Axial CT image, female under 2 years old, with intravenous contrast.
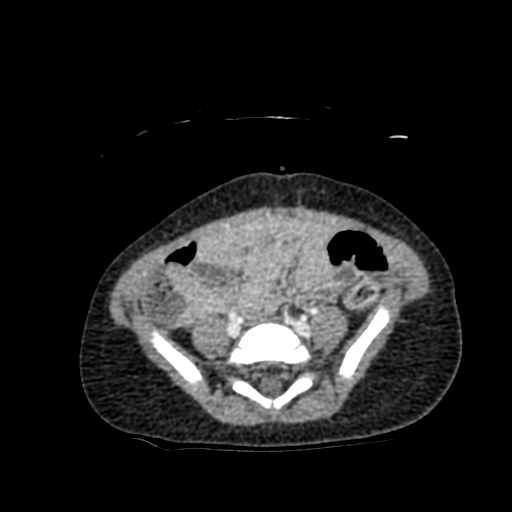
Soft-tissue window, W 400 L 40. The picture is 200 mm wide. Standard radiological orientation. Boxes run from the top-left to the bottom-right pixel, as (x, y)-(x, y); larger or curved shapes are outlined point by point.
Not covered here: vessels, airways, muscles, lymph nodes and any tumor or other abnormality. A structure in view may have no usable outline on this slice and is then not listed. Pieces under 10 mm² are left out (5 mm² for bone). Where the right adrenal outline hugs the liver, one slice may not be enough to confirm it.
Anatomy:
- Large intestine: outline (193, 239) (197, 242) (197, 253) (192, 264) (187, 268) (166, 266) (167, 275) (189, 296) (192, 303) (191, 316) (181, 328) (165, 328) (152, 321) (144, 312) (141, 304) (142, 287) (149, 271) (155, 264) (174, 249); outline (345, 228) (361, 228) (371, 233) (386, 250) (390, 259) (389, 281) (383, 287) (379, 300) (362, 310) (348, 309) (345, 303) (346, 292) (358, 280) (357, 272) (351, 267) (332, 265) (325, 255) (328, 238) (338, 230)
- Small intestine: outline (267, 214) (285, 215) (332, 227) (322, 244) (323, 258) (332, 268) (353, 271) (354, 281) (341, 291) (336, 302) (326, 301) (312, 307) (286, 302) (275, 314) (258, 321) (250, 321) (235, 310) (194, 319) (194, 300) (173, 279) (169, 269) (189, 270) (198, 258) (202, 237)
- Bones: outline (154, 332) (157, 333) (173, 348) (187, 358) (199, 372) (201, 378) (195, 382) (190, 382) (187, 380) (155, 347) (152, 341) (154, 337); outline (268, 323) (278, 324) (286, 328) (299, 341) (299, 344) (306, 349) (308, 357) (303, 361) (295, 363) (282, 360) (259, 360) (250, 363) (231, 361) (232, 352) (239, 347) (240, 341) (247, 336) (250, 330) (260, 324); outline (304, 377) (308, 377) (311, 380) (311, 385) (307, 389) (293, 396) (278, 408) (276, 408) (272, 402) (269, 407) (265, 407) (254, 399) (236, 391) (233, 388) (233, 385) (236, 381) (242, 381) (248, 384) (263, 397) (273, 401) (283, 395) (297, 380); outline (380, 308) (387, 311) (388, 320) (386, 324) (366, 347) (353, 373) (349, 377) (345, 377) (340, 373) (340, 368) (347, 351) (368, 327)
- Skin surface: outline (282, 169) (323, 174) (378, 194) (407, 215) (440, 250) (454, 279) (463, 336) (459, 368) (443, 399) (430, 413) (406, 427) (350, 445) (291, 452) (189, 449) (160, 439) (137, 440) (104, 422) (84, 395) (78, 353) (88, 305) (105, 268) (129, 243) (196, 195) (242, 174)